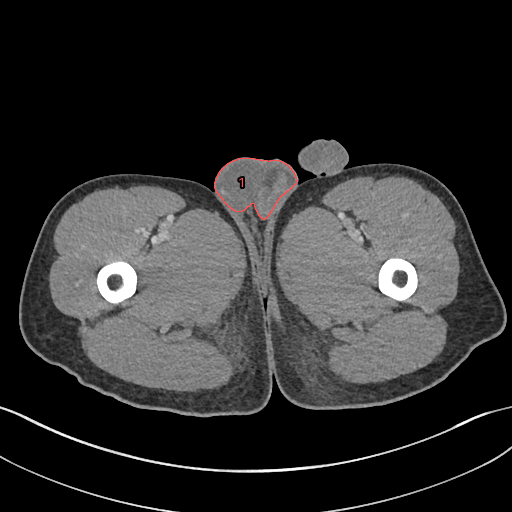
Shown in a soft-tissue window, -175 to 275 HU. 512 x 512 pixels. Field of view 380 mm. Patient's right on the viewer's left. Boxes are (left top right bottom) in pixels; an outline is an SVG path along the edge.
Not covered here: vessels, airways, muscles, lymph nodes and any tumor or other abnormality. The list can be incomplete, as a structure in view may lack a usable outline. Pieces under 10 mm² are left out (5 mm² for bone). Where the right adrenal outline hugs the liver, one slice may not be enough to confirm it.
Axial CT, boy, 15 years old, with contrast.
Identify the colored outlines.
1: gonad (testis)
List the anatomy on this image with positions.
Gonad (testis): outline M238 158L279 160L287 164L295 174L296 183L279 198L264 219L258 215L253 203L242 211H235L223 201L215 190L214 182L219 171L227 163Z; 19.3 cm². Bones at (97 261 137 303); (378 258 418 300). Skin surface at outline M317 140L338 143L356 165L399 164L429 174L447 188L465 215L481 258L503 302L506 320L496 336L476 348L436 385L401 401L356 409L302 407L275 392L253 413L205 417L182 415L140 409L96 391L40 357L27 344L18 317L24 276L48 214L69 191L90 180L115 174L164 176L208 185L233 160L258 158L294 164L302 150Z.